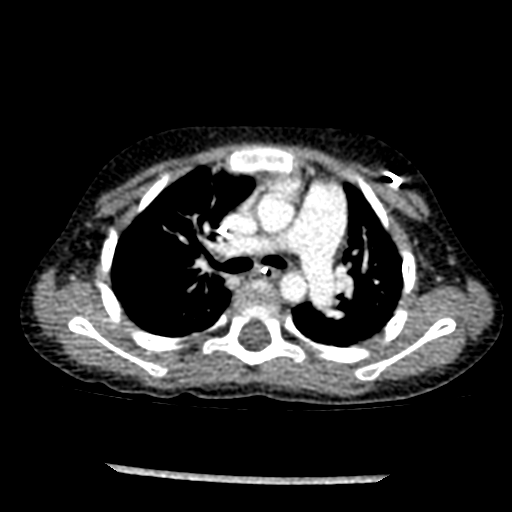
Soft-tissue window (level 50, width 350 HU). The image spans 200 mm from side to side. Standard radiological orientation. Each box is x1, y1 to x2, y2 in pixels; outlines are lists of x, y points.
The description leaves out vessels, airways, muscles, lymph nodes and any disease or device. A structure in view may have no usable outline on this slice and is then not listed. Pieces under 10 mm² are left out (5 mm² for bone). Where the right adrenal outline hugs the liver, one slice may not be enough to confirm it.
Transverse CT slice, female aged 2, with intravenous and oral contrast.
Structures:
Right lung: outline [202, 167, 212, 176, 225, 174, 233, 179, 247, 177, 253, 181, 249, 193, 214, 223, 207, 218, 201, 222, 201, 215, 196, 211, 178, 213, 190, 221, 203, 249, 188, 267, 195, 272, 195, 280, 186, 292, 191, 294, 201, 279, 205, 281, 217, 276, 229, 293, 229, 301, 207, 327, 177, 336, 154, 333, 129, 316, 114, 291, 112, 265, 116, 247, 124, 232, 164, 190] with a hole [163, 224, 181, 232, 189, 243, 183, 244, 165, 232]; x1=213 y1=258 x2=251 y2=273
Heart: outline [302, 173, 330, 176, 345, 193, 347, 220, 332, 259, 322, 265, 309, 265, 277, 253, 226, 255, 218, 239, 219, 227, 225, 216, 265, 182]
Spinal canal: outline [256, 319, 261, 321, 266, 326, 270, 335, 270, 342, 265, 349, 261, 350, 243, 348, 239, 344, 236, 338, 236, 334, 247, 322]
Esophagus: x1=258 y1=266 x2=278 y2=278
Left lung: outline [386, 239, 390, 241, 401, 261, 401, 286, 388, 317, 377, 329, 343, 345, 322, 338, 316, 340, 308, 329, 301, 331, 294, 321, 293, 310, 302, 304, 309, 304, 313, 311, 335, 322, 347, 317, 344, 307, 354, 301, 356, 291, 352, 259, 360, 259, 359, 273, 366, 276, 378, 265, 376, 261, 371, 261, 371, 252]; outline [347, 185, 353, 187, 362, 196, 376, 218, 376, 221, 374, 223, 362, 224, 359, 227, 359, 234, 361, 238, 361, 242, 359, 245, 350, 244, 350, 226, 352, 220, 350, 217, 350, 201, 348, 199, 348, 194, 345, 189]
Bones: outline [75, 317, 82, 317, 87, 320, 100, 336, 116, 348, 144, 362, 148, 362, 157, 365, 161, 368, 164, 368, 166, 371, 163, 375, 151, 374, 134, 361, 117, 353, 94, 337, 72, 331, 68, 324]; x1=98 y1=284 x2=119 y2=322; x1=101 y1=230 x2=116 y2=271; x1=134 y1=332 x2=174 y2=351; outline [164, 175, 167, 178, 165, 185, 142, 209, 138, 209, 141, 200, 145, 194, 150, 188, 161, 180]; outline [254, 308, 257, 312, 265, 310, 264, 314, 268, 318, 273, 318, 278, 322, 279, 334, 282, 340, 297, 346, 303, 352, 304, 357, 301, 361, 297, 362, 293, 357, 281, 355, 260, 363, 250, 364, 224, 349, 213, 349, 209, 353, 204, 353, 204, 345, 209, 340, 225, 337, 230, 332, 233, 319, 237, 316, 243, 317, 245, 315, 244, 312] with a hole [254, 315, 259, 316, 265, 322, 272, 339, 272, 342, 259, 352, 249, 352, 237, 342, 237, 336, 241, 326, 250, 316]; x1=210 y1=316 x2=225 y2=330; outline [257, 148, 276, 149, 290, 154, 292, 156, 292, 168, 288, 172, 269, 170, 264, 168, 251, 171, 240, 171, 233, 170, 231, 168, 232, 167, 230, 164, 230, 157, 235, 152, 239, 152, 242, 150, 253, 150]; x1=286 y1=318 x2=313 y2=345; x1=318 y1=345 x2=367 y2=362; outline [444, 318, 449, 318, 455, 323, 455, 326, 452, 331, 424, 342, 409, 353, 405, 354, 389, 365, 387, 365, 375, 377, 371, 379, 360, 379, 357, 377, 355, 373, 357, 370, 387, 360, 401, 353, 422, 338, 437, 321]; outline [357, 179, 360, 179, 371, 189, 375, 197, 381, 204, 388, 219, 387, 225, 384, 225, 381, 218, 364, 194]; x1=386 y1=310 x2=406 y2=340; x1=402 y1=252 x2=415 y2=291
Skin surface: outline [206, 124, 339, 126, 373, 136, 404, 156, 427, 181, 457, 236, 499, 297, 501, 321, 485, 354, 464, 373, 432, 391, 399, 401, 357, 407, 304, 405, 270, 399, 146, 397, 80, 381, 51, 365, 30, 344, 20, 319, 22, 296, 36, 265, 88, 185, 113, 156, 157, 132]